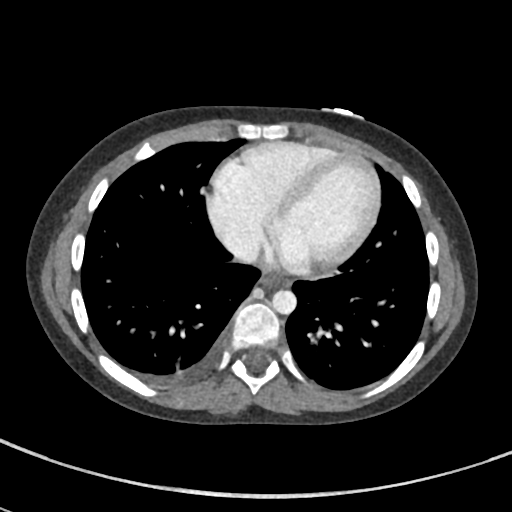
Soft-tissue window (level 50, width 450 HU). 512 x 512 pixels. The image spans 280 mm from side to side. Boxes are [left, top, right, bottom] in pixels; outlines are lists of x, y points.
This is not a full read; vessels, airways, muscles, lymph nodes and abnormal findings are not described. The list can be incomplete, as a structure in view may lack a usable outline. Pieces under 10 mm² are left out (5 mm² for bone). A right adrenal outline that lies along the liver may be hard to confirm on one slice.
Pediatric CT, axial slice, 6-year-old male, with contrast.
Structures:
- Right lung: outline 231,140 239,140 241,144 219,161 198,193 203,199 213,236 230,257 223,263 250,266 258,271 259,276 196,361 184,366 180,353 173,362 173,370 166,373 129,367 102,344 86,308 82,265 94,213 108,189 140,162 178,144 with a hole 179,317 186,321 184,340 177,335 173,338 167,336 167,329 172,323 176,325 with a hole 198,321 204,325 194,330 191,324 with a hole 149,329 159,331 152,340 147,332; about 78.7 cm² on this slice
- Heart: outline 272,141 347,152 366,159 375,169 380,192 375,220 357,248 329,271 289,276 251,265 231,254 214,231 206,191 216,168 248,144; about 56.1 cm² on this slice
- Spinal canal: [245, 346, 268, 371]
- Esophagus: [260, 275, 284, 290]
- Left lung: outline 377,166 390,172 401,183 421,219 430,266 426,316 418,340 391,373 361,388 333,391 308,379 287,346 284,324 296,306 291,286 297,279 315,279 329,274 364,240 380,206; about 57.0 cm² on this slice
- Skeleton: [71, 235, 82, 269]; [71, 289, 87, 331]; [88, 179, 107, 211]; outline 100,356 104,356 111,360 124,371 136,378 149,389 154,391 155,393 153,395 143,395 118,381 104,369 100,363; [136, 143, 154, 159]; [220, 352, 228, 367]; outline 237,360 239,360 243,364 245,367 245,372 253,378 262,378 266,374 267,368 273,361 277,363 279,370 271,378 263,383 255,393 253,393 250,386 232,369 232,366; [233, 304, 278, 347]; [240, 125, 260, 138]; [263, 126, 286, 139]; outline 287,351 289,352 291,362 301,376 301,379 297,377 284,362 283,356; outline 420,342 423,343 423,351 414,366 406,374 390,386 367,396 366,394 380,386 390,377 414,347; [403, 176, 420, 206]; [426, 232, 438, 264]; [427, 283, 440, 317]
- Outer skin contour: outline 206,105 347,110 406,140 442,177 463,214 471,236 477,266 477,300 471,326 459,351 439,376 416,396 384,413 336,424 182,423 145,415 112,401 78,375 55,349 36,315 26,278 30,238 46,200 74,164 118,128 157,112